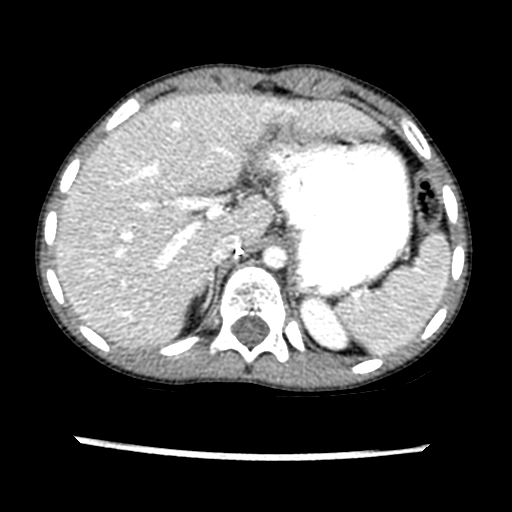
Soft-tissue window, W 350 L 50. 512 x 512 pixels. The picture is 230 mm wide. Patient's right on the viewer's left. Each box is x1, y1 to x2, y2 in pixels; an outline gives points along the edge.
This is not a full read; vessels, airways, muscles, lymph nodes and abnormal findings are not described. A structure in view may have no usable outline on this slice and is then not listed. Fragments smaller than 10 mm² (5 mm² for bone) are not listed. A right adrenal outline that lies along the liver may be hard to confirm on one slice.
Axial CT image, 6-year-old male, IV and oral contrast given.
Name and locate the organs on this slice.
- Spinal canal: x1=234 y1=318 x2=267 y2=346
- Liver: outline [206, 92, 233, 92, 281, 100, 335, 101, 363, 112, 377, 122, 383, 132, 317, 133, 272, 129, 266, 133, 253, 149, 233, 188, 239, 200, 258, 193, 274, 207, 274, 214, 261, 238, 205, 274, 187, 305, 183, 324, 174, 338, 154, 347, 119, 345, 86, 324, 62, 288, 56, 264, 56, 239, 62, 211, 85, 163, 115, 130, 164, 99]; 83.7 cm²
- Spleen: outline [434, 232, 445, 236, 449, 255, 445, 288, 434, 311, 420, 331, 401, 347, 384, 355, 367, 350, 336, 313, 337, 304, 376, 289, 388, 274, 406, 266]; 14.6 cm²
- Stomach: outline [285, 134, 372, 134, 395, 148, 406, 163, 411, 185, 412, 221, 405, 246, 383, 273, 344, 295, 311, 295, 298, 287, 293, 274, 294, 234, 274, 200, 273, 184, 253, 168, 257, 150, 268, 140]; 38.8 cm²
- Large intestine: x1=414 y1=170 x2=441 y2=237; 2.7 cm²
- Right adrenal gland: x1=198 y1=270 x2=214 y2=313
- Left adrenal gland: x1=293 y1=283 x2=302 y2=297
- Left kidney: x1=300 y1=297 x2=348 y2=350; 3.5 cm²
- Bones: x1=45 y1=212 x2=56 y2=244; x1=46 y1=270 x2=63 y2=303; x1=60 y1=159 x2=79 y2=192; x1=80 y1=326 x2=109 y2=351; x1=106 y1=99 x2=139 y2=129; x1=161 y1=337 x2=197 y2=356; outline [245, 267, 264, 270, 274, 279, 279, 288, 285, 313, 281, 337, 288, 355, 284, 361, 280, 361, 269, 350, 261, 351, 250, 361, 233, 348, 215, 347, 213, 352, 211, 350, 223, 324, 220, 307, 225, 289] with a hole [246, 306, 259, 306, 262, 310, 256, 313, 270, 328, 266, 338, 250, 352, 230, 332, 230, 326, 247, 313, 243, 309]; x1=285 y1=321 x2=303 y2=350; x1=352 y1=359 x2=381 y2=373; outline [403, 122, 410, 122, 420, 132, 429, 148, 430, 156, 428, 158, 420, 154, 408, 139, 404, 131]; x1=422 y1=309 x2=446 y2=339; x1=442 y1=186 x2=457 y2=222; x1=451 y1=246 x2=464 y2=279
- Skin surface: outline [212, 63, 252, 66, 317, 64, 345, 72, 399, 100, 419, 120, 443, 154, 460, 187, 468, 213, 471, 273, 461, 307, 447, 331, 426, 354, 408, 367, 361, 387, 318, 394, 239, 383, 153, 383, 123, 375, 93, 359, 68, 338, 50, 314, 36, 275, 35, 238, 44, 198, 63, 160, 97, 119, 132, 89, 169, 72]